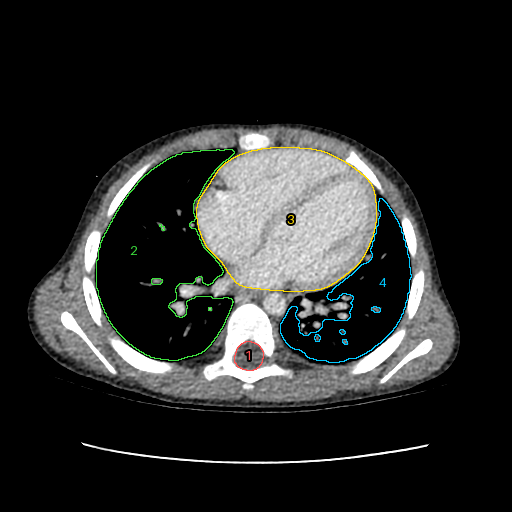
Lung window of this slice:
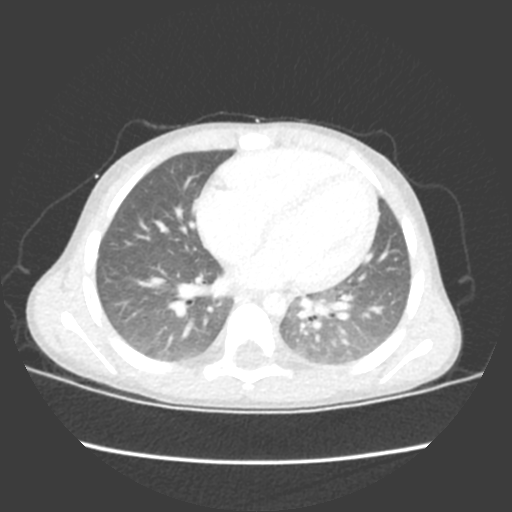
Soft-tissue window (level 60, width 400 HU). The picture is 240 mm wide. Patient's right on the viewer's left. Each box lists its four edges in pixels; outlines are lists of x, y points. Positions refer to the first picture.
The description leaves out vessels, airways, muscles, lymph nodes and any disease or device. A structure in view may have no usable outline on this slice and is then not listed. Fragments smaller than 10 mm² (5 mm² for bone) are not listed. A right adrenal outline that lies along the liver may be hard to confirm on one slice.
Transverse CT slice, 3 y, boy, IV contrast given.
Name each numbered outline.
1: spinal canal
2: right lung
3: heart
4: left lung
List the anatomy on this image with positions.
Spinal canal: outline (245, 341) (251, 341) (258, 344) (263, 351) (262, 362) (256, 369) (242, 369) (238, 367) (234, 362) (234, 355) (237, 347)
Right lung: outline (216, 149) (232, 149) (234, 153) (214, 171) (194, 201) (195, 219) (189, 225) (196, 229) (203, 246) (223, 272) (208, 285) (200, 276) (193, 283) (180, 283) (175, 289) (176, 299) (168, 306) (181, 317) (186, 313) (186, 301) (195, 296) (228, 297) (233, 302) (217, 336) (201, 353) (178, 360) (150, 357) (129, 344) (104, 312) (96, 288) (100, 242) (123, 200) (151, 169) (182, 152)
Left lung: outline (379, 198) (393, 212) (407, 247) (411, 277) (403, 313) (380, 343) (356, 358) (339, 362) (309, 358) (285, 342) (280, 333) (280, 323) (291, 306) (297, 307) (295, 315) (299, 320) (299, 331) (304, 335) (317, 331) (324, 319) (346, 320) (350, 316) (351, 295) (343, 293) (332, 300) (326, 296) (371, 258) (370, 248) (380, 215)
Heart: outline (270, 147) (311, 148) (327, 152) (358, 170) (373, 187) (376, 222) (369, 246) (353, 269) (327, 287) (283, 291) (239, 285) (201, 237) (196, 207) (217, 170) (239, 154)
Esophagus: left=238, top=290, right=262, bottom=300
Skeleton: outline (65, 311) (71, 314) (87, 338) (114, 369) (114, 373) (111, 372) (105, 366) (103, 362) (77, 333) (64, 326) (61, 322) (61, 314); outline (85, 277) (88, 278) (92, 283) (98, 299) (100, 307) (100, 325) (94, 321) (86, 305) (82, 284) (83, 279); outline (93, 231) (99, 232) (100, 237) (94, 262) (90, 270) (87, 271) (84, 263) (84, 249) (87, 239); outline (147, 165) (148, 166) (133, 184) (114, 211) (110, 215) (108, 215) (108, 209) (116, 194) (132, 176); outline (113, 339) (119, 340) (147, 358) (169, 365) (170, 368) (162, 373) (154, 373) (140, 370) (134, 367) (128, 363) (115, 350) (111, 343); outline (246, 305) (255, 306) (265, 314) (272, 328) (273, 350) (271, 355) (265, 354) (261, 346) (249, 337) (237, 346) (231, 361) (236, 367) (243, 370) (251, 371) (274, 364) (287, 373) (260, 378) (252, 382) (250, 388) (245, 388) (243, 386) (246, 382) (232, 375) (219, 375) (208, 379) (204, 374) (204, 369) (224, 357) (228, 322) (232, 314) (238, 308); left=241, top=133, right=268, bottom=149; outline (351, 152) (353, 152) (372, 171) (379, 182) (381, 188) (380, 189) (373, 184) (354, 165) (346, 161); outline (400, 330) (404, 330) (404, 335) (400, 343) (382, 362) (373, 369) (368, 371) (361, 373) (352, 372) (355, 366) (361, 360); outline (425, 339) (429, 339) (432, 342) (431, 348) (426, 353) (412, 358) (384, 382) (380, 381) (405, 356); left=402, top=218, right=416, bottom=255; outline (420, 271) (423, 272) (424, 287) (417, 309) (413, 316) (409, 317) (407, 308) (412, 281) (415, 275)
Outer skin contour: outline (274, 123) (312, 125) (347, 136) (384, 158) (406, 182) (425, 222) (441, 283) (458, 327) (458, 347) (450, 365) (425, 383) (386, 395) (306, 407) (254, 408) (162, 401) (89, 379) (55, 361) (38, 343) (30, 327) (30, 298) (37, 284) (65, 250) (94, 189) (108, 170) (145, 144) (186, 128) (208, 124)